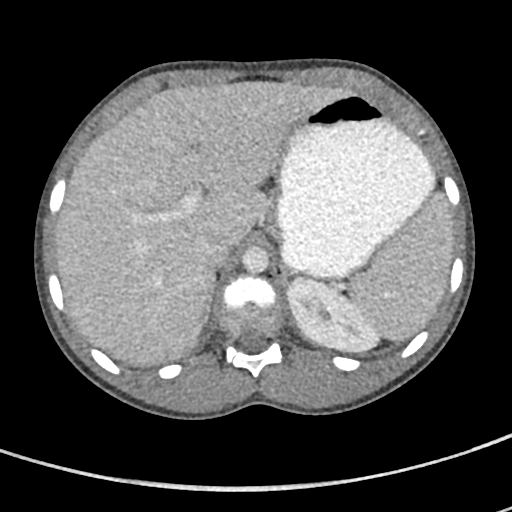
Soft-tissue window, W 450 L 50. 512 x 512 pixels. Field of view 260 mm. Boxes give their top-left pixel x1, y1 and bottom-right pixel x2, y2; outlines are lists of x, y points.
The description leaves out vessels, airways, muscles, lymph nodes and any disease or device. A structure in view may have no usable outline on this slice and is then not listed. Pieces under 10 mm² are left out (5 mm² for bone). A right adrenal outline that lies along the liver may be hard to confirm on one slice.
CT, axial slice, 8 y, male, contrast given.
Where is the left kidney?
Outline [297, 277, 319, 280, 344, 296, 376, 329, 380, 337, 378, 344, 364, 351, 344, 352, 324, 347, 309, 339, 297, 323, 287, 299, 288, 285]; 11.6 cm².
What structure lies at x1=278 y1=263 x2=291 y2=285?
Left adrenal gland.
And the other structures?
Spinal canal: x1=240 y1=329 x2=265 y2=353
Liver: outline [236, 82, 321, 85, 343, 88, 349, 93, 305, 115, 288, 134, 261, 184, 250, 228, 213, 274, 202, 309, 201, 329, 192, 348, 172, 359, 150, 364, 132, 364, 117, 359, 81, 333, 64, 298, 57, 261, 56, 230, 70, 177, 84, 154, 106, 131, 153, 96, 177, 88]; 119.4 cm²
Spleen: outline [436, 192, 445, 196, 452, 228, 452, 255, 445, 290, 437, 310, 424, 327, 407, 339, 392, 341, 385, 338, 354, 303, 350, 287, 367, 268, 375, 252, 402, 231]; 23.7 cm²
Stomach: outline [347, 96, 364, 98, 402, 127, 425, 154, 436, 183, 409, 221, 375, 248, 356, 271, 339, 278, 299, 274, 282, 260, 278, 251, 274, 213, 278, 161, 288, 137, 303, 119]; 54.7 cm²
Right adrenal gland: x1=204 y1=283 x2=216 y2=323
Bones: x1=49 y1=275 x2=63 y2=309; x1=50 y1=180 x2=65 y2=211; x1=91 y1=349 x2=119 y2=373; x1=159 y1=364 x2=180 y2=378; x1=224 y1=278 x2=275 y2=307; outline [274, 343, 276, 343, 279, 346, 281, 354, 280, 361, 276, 363, 267, 363, 262, 367, 256, 376, 254, 376, 246, 367, 237, 367, 231, 361, 227, 360, 227, 349, 229, 347, 232, 347, 237, 352, 241, 352, 249, 356, 257, 355, 264, 352]; x1=333 y1=357 x2=359 y2=370; x1=402 y1=332 x2=427 y2=357; x1=444 y1=177 x2=459 y2=204; x1=451 y1=259 x2=462 y2=291
Skin surface: outline [295, 58, 333, 58, 369, 66, 407, 91, 437, 124, 463, 176, 473, 220, 473, 279, 461, 318, 440, 352, 414, 377, 386, 395, 345, 413, 308, 415, 252, 406, 218, 417, 192, 420, 164, 417, 133, 407, 85, 377, 62, 352, 44, 318, 34, 273, 34, 233, 38, 206, 50, 171, 74, 130, 93, 107, 121, 82, 145, 68, 182, 60]